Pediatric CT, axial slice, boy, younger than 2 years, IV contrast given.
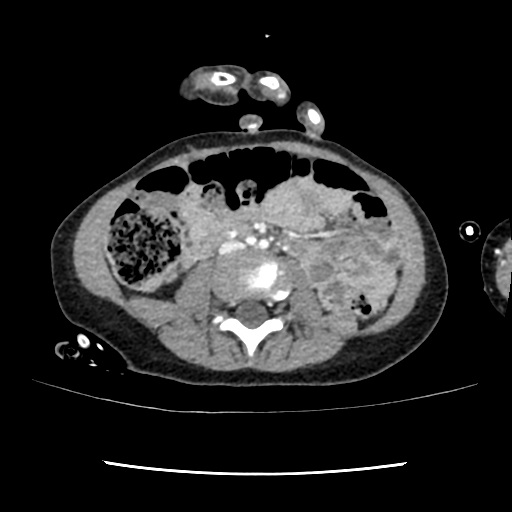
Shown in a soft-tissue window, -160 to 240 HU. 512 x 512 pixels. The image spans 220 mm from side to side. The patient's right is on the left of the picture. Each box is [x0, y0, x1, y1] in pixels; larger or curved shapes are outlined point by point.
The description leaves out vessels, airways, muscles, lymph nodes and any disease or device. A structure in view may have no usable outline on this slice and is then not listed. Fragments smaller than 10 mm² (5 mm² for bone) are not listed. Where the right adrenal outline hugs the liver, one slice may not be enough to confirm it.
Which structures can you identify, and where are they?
The large bowel is at outline 125,196 145,208 177,210 190,231 192,265 180,277 151,293 136,291 119,283 103,253 106,224; outline 249,145 270,145 289,150 291,175 273,186 259,205 229,211 222,188 215,182 205,185 196,182 192,179 188,166 192,160 212,152; [347, 289, 387, 319]. Small bowel: outline 293,152 345,164 359,173 385,203 397,228 403,256 395,290 386,299 378,299 366,289 357,287 348,295 344,309 324,310 304,268 293,258 285,237 298,238 302,234 261,220 254,221 251,233 244,237 239,237 232,227 224,229 226,239 217,246 214,254 195,259 192,231 178,208 144,206 129,194 134,183 149,171 188,161 191,180 203,187 216,184 228,212 256,208 272,189 292,177. The bone is at [213, 72, 231, 84]; outline 218,319 234,319 250,329 257,328 268,320 278,320 281,323 281,326 279,329 268,333 257,344 254,350 250,352 244,342 233,331 223,329 220,326; [249, 263, 276, 288]; [265, 78, 278, 89]; [275, 291, 285, 299]; [309, 112, 317, 121]. The body surface (skin) is at outline 300,106 312,108 319,115 325,130 339,146 402,186 419,205 437,237 447,270 445,303 431,332 408,355 374,375 337,385 194,385 137,371 100,341 72,326 56,296 50,254 58,227 81,202 168,144 188,136 222,130 246,114 258,116 265,130 299,130 297,109; outline 206,66 237,66 272,74 283,83 288,99 285,103 279,105 271,101 255,99 243,91 232,105 218,105 203,101 189,91 188,80 197,70; [480, 228, 510, 301].